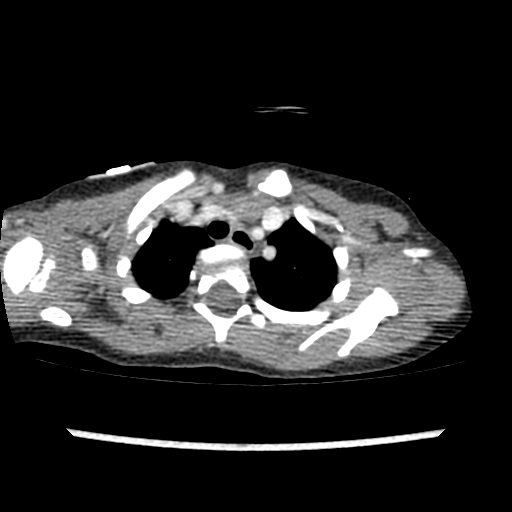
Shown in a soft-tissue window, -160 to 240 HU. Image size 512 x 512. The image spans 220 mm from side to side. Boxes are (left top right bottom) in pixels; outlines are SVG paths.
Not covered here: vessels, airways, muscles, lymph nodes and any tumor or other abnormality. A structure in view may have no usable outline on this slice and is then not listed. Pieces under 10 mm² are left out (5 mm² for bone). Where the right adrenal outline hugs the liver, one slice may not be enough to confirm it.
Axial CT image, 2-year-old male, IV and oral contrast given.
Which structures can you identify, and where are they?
Spinal canal: outline M218 282L229 285L236 296L237 301L235 307L231 311L224 313L216 311L209 301L210 290Z
Right lung: outline M163 220L181 227L200 228H205L214 221H221L228 228L223 237L215 238L212 244L198 250L189 271L187 284L179 293L166 298L156 297L144 289L132 270L136 254Z
Left lung: outline M291 220L329 250L335 265V279L328 294L307 309H285L266 300L258 290L252 274V262L256 258L273 264L278 248L269 239Z
Thymus: outline M212 195H257L269 198L273 201L269 204L263 205L261 207V215L256 220L250 222L240 219L229 206L214 202L210 197Z
Esophagus: (230 227 256 253)
Bones: outline M27 237L37 240L42 247V255L38 269L35 273L37 275L41 272L44 267L43 264L47 259L54 262V267L50 270L45 281V286L41 291L35 292L30 290V284L28 282L21 291L15 294L5 280L3 265L5 257L10 249Z; (41 307 71 325); (82 248 96 269); (116 257 130 277); (122 287 149 303); outline M184 171L190 172L193 176V180L187 185L182 186L175 193L170 194L162 203L158 204L132 231L128 232V218L139 200L155 185L167 179L174 178Z; (136 224 152 244); outline M197 303L204 304L214 315L222 318H232L236 315L237 311L245 304L249 307L251 313L245 314L233 321L227 330L225 338L222 341H217L215 335L216 332L212 324L195 309L194 304Z; outline M236 266L243 272L248 284V288L243 293L239 292L223 278L218 279L209 287L207 291L203 293H200L197 290L202 276L210 275L214 277L216 274L224 272L226 268Z; outline M221 244L234 246L238 248L243 254L237 258H228L225 260L210 263L205 262L202 259L200 256L202 251Z; (251 315 265 327); outline M258 299L279 310L288 312H309L326 310L329 313L324 320L314 325L273 322L257 307L256 300Z; outline M276 170H281L285 173L291 186L290 191L282 196H275L266 193L258 188V185L263 182L272 172Z; (294 208 314 231); outline M377 287L385 290L396 302L397 312L394 315H386L380 320L373 333L358 342L346 355L340 356L338 355V351L350 336V329L347 327L327 331L305 349L301 350L299 348L311 335L327 324H331L335 320L352 313Z; (333 278 350 302); (334 247 348 269)
Skin surface: outline M176 160L224 166L284 162L360 180L393 193L457 260L471 304L466 324L446 343L411 363L371 373L313 379H273L208 368L126 367L73 349L33 343L19 337L1 305L4 301L0 280L1 215L20 203L99 172L131 164Z